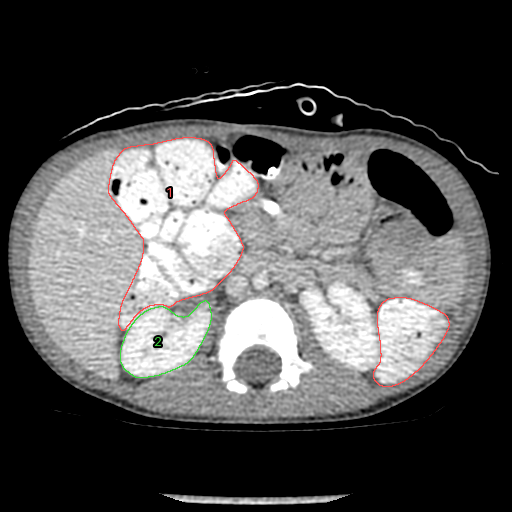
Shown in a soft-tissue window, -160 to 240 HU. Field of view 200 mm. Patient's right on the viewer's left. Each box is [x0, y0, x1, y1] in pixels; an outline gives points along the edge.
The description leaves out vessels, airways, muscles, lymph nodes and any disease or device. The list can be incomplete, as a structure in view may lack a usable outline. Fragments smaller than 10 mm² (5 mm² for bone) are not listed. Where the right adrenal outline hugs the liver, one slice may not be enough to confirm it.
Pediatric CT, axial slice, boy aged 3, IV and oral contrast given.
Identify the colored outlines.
1: large bowel
2: right kidney
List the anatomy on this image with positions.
| Structure | Location |
|---|---|
| Liver | outline 116,146 120,149 109,167 107,195 140,239 141,247 137,265 117,310 115,335 119,375 117,379 109,380 77,363 48,337 30,295 27,260 36,217 60,176 83,158 |
| Large bowel | outline 182,137 201,138 211,144 218,178 232,160 236,160 257,180 257,192 252,198 224,212 243,249 231,271 212,290 182,299 169,307 150,305 121,330 118,325 120,306 140,263 143,239 108,193 112,165 124,148; outline 394,297 411,298 439,310 447,316 449,326 441,342 417,371 398,384 382,386 373,378 373,371 381,355 377,311 383,301 |
| Right kidney | outline 204,300 209,303 210,324 197,351 187,363 148,377 135,377 123,368 120,362 121,345 127,330 140,314 150,308 163,306 183,317 |
| Small bowel | outline 243,132 273,138 294,151 385,145 416,157 448,191 461,217 467,251 467,279 459,311 450,313 406,294 390,295 375,305 342,279 322,280 309,263 293,254 263,246 248,249 227,213 258,194 259,180 236,157 218,174 211,139 |
| Vertebral canal | [237, 344, 281, 382] |
| Duodenum | outline 260,249 277,252 301,262 309,272 308,280 305,283 291,283 268,271 258,270 248,272 240,270 239,265 244,255 253,250 |
| Left kidney | outline 332,282 340,282 352,288 364,300 371,315 378,342 378,359 374,366 365,371 352,371 329,357 316,337 299,300 304,289 316,286 325,293 |
| Bone | outline 250,299 276,302 291,320 296,336 297,356 311,365 307,371 299,374 299,381 295,386 289,384 285,389 271,390 271,386 281,379 282,359 269,346 254,343 236,357 231,367 233,378 243,384 246,390 238,393 227,388 227,382 223,379 224,367 219,360 220,341 225,333 228,316 |
| Body surface (skin) | outline 168,115 203,116 248,128 378,129 417,140 450,160 464,175 477,199 490,247 489,281 483,307 469,341 452,365 428,387 381,413 357,420 302,425 217,425 153,419 93,397 52,370 26,337 12,300 7,245 16,204 38,167 69,142 99,130 |